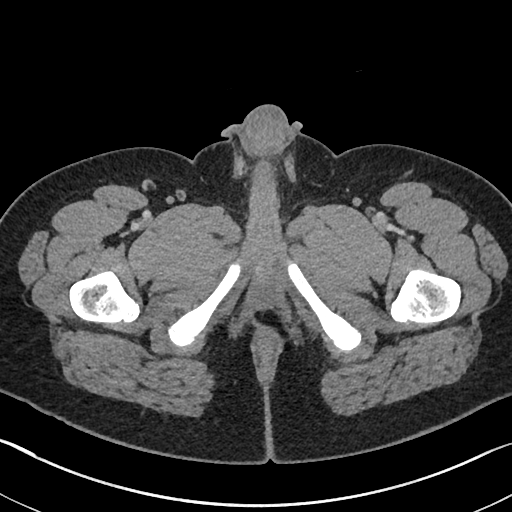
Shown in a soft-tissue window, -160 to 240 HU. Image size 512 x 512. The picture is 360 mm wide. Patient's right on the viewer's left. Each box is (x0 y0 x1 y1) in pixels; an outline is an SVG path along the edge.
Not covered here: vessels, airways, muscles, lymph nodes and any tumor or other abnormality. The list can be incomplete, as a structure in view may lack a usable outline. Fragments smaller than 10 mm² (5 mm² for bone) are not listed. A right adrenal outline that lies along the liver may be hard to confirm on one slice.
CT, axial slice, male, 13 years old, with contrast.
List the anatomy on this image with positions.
- Right proximal femur: outline M106 270H111L115 273L125 292L138 304L139 315L134 321H88L78 317L72 311L69 302L71 285L78 280Z
- Left proximal femur: outline M413 269L446 276L457 282L461 290V300L457 310L449 318L434 323L414 321L400 323L392 318L390 307L397 297L407 273Z
- Other bones: outline M232 265H237L239 267L237 278L218 302L203 328L191 342L185 345H178L173 342L169 334L170 328L185 314L201 305L214 292Z; outline M291 264L297 266L318 298L333 313L346 321L358 332L360 338L356 346L351 349H341L326 333L317 314L290 277L288 268Z
- Skin surface: outline M264 105L277 107L308 135L336 152L372 144L413 148L475 172L510 199L511 397L435 433L381 451L319 463H265L243 467L180 461L119 447L86 435L21 401L1 395V213L33 183L64 166L124 148H160L190 156Z